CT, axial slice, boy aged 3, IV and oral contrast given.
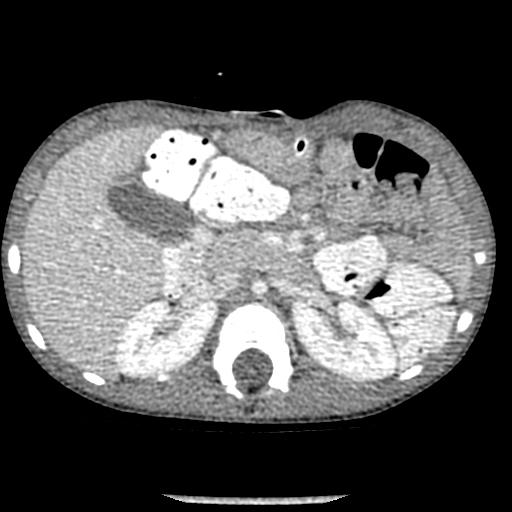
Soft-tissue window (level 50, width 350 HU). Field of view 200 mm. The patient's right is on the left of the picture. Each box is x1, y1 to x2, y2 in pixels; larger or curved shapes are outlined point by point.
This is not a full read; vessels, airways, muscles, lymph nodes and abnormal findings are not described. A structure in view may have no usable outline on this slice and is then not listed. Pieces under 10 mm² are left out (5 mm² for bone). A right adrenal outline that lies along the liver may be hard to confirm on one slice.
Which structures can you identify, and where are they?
- Spinal canal: x1=232 y1=348 x2=272 y2=387
- Liver: outline [150, 123, 162, 126, 143, 150, 133, 173, 112, 176, 103, 194, 107, 209, 122, 224, 156, 243, 160, 275, 157, 293, 135, 308, 117, 331, 112, 359, 118, 378, 110, 381, 62, 359, 34, 321, 24, 296, 23, 233, 30, 207, 50, 168, 60, 157, 107, 130]
- Gallbladder: outline [116, 178, 132, 180, 179, 206, 191, 217, 192, 232, 181, 241, 172, 243, 158, 240, 125, 223, 110, 209, 106, 201, 107, 188, 110, 182]
- Spleen: x1=456 y1=256 x2=472 y2=307
- Stomach: outline [237, 127, 262, 129, 294, 140, 301, 136, 308, 137, 314, 149, 313, 165, 309, 175, 301, 183, 285, 185, 254, 165, 229, 153, 223, 146, 224, 138, 229, 131]
- Duodenum: outline [242, 230, 254, 230, 269, 247, 284, 250, 307, 261, 317, 277, 319, 287, 317, 289, 301, 287, 244, 262, 235, 262, 216, 271, 211, 270, 208, 266, 208, 259, 214, 242, 226, 233]
- Small intestine: outline [353, 127, 370, 128, 405, 138, 427, 150, 437, 162, 463, 215, 470, 240, 470, 248, 461, 260, 454, 285, 425, 260, 414, 257, 391, 259, 375, 231, 331, 239, 309, 248, 298, 228, 276, 227, 290, 210, 294, 191, 311, 177, 323, 140, 333, 132]
- Large intestine: outline [172, 127, 206, 135, 221, 151, 255, 168, 290, 192, 287, 210, 279, 220, 247, 221, 214, 236, 205, 266, 213, 272, 212, 280, 225, 292, 221, 298, 190, 293, 173, 301, 162, 296, 160, 249, 162, 245, 185, 242, 196, 227, 194, 216, 187, 207, 149, 188, 140, 177, 142, 159, 149, 145, 160, 133]; outline [368, 234, 379, 239, 390, 261, 420, 261, 441, 274, 450, 284, 455, 301, 455, 318, 443, 347, 399, 374, 398, 354, 380, 313, 353, 295, 326, 289, 313, 262, 318, 248]
- Right kidney: outline [190, 296, 208, 298, 215, 302, 218, 309, 195, 355, 170, 373, 150, 377, 122, 374, 115, 363, 115, 348, 126, 321, 154, 300, 163, 299, 174, 306]
- Left kidney: outline [294, 300, 305, 302, 320, 313, 340, 340, 347, 338, 349, 333, 338, 318, 338, 305, 346, 301, 366, 313, 380, 325, 391, 343, 396, 357, 394, 371, 381, 379, 356, 382, 324, 366, 307, 352, 296, 334, 291, 310]
- Skeleton: x1=8 y1=245 x2=20 y2=272; x1=28 y1=324 x2=45 y2=348; x1=84 y1=372 x2=104 y2=384; outline [246, 305, 259, 305, 268, 309, 283, 325, 284, 341, 288, 347, 289, 364, 292, 368, 287, 379, 288, 389, 285, 392, 268, 383, 273, 372, 272, 360, 267, 353, 257, 347, 242, 350, 231, 365, 235, 380, 234, 387, 241, 397, 226, 390, 227, 386, 214, 367, 214, 355, 220, 342, 224, 320, 237, 308]; x1=400 y1=365 x2=421 y2=379; x1=457 y1=312 x2=472 y2=331; x1=477 y1=254 x2=483 y2=263
- Outer skin contour: outline [125, 99, 158, 99, 213, 109, 291, 114, 308, 114, 342, 101, 366, 99, 396, 106, 435, 126, 457, 149, 477, 180, 495, 235, 495, 269, 489, 301, 475, 338, 463, 357, 434, 384, 387, 411, 362, 419, 310, 425, 231, 425, 134, 415, 98, 405, 55, 380, 30, 354, 1, 300, 1, 296, 5, 296, 0, 270, 4, 222, 1, 215, 26, 162, 56, 127, 86, 108]